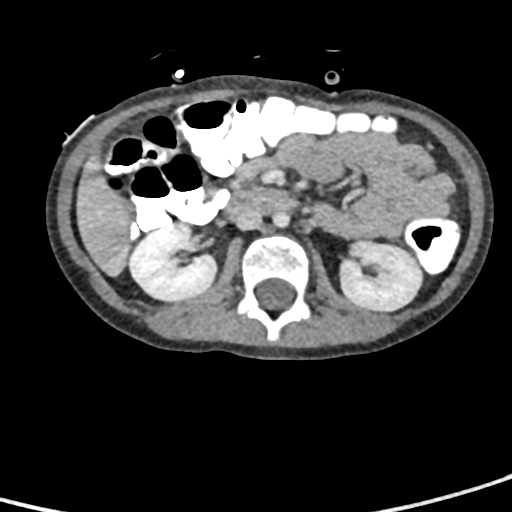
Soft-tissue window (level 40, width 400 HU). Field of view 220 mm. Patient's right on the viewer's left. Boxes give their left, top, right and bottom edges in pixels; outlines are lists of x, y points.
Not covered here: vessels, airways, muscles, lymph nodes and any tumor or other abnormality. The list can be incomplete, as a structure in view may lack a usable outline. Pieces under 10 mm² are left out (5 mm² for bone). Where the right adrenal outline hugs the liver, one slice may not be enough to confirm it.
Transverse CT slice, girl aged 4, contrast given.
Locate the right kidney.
Outline (176, 222) (188, 225) (191, 236) (186, 244) (169, 255) (170, 263) (177, 268) (186, 267) (207, 254) (214, 259) (216, 272) (210, 286) (202, 293) (187, 299) (163, 301) (149, 295) (136, 282) (130, 272) (129, 259) (144, 237); about 8.1 cm² on this slice.
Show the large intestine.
Outline (270, 95) (332, 113) (388, 113) (397, 120) (398, 127) (394, 133) (374, 130) (328, 134) (291, 132) (271, 153) (249, 157) (241, 163) (227, 181) (230, 188) (227, 202) (207, 225) (174, 220) (148, 231) (132, 244) (136, 206) (117, 193) (129, 186) (138, 169) (159, 166) (180, 151) (180, 136) (171, 117) (173, 109) (179, 104) (197, 100) (256, 99); left=404, top=217, right=460, bottom=274; left=407, top=129, right=421, bottom=142; about 32.9 cm² on this slice.
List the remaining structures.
Spinal canal: left=256, top=278, right=294, bottom=310
Liver: outline (97, 145) (100, 146) (101, 175) (105, 183) (135, 208) (135, 216) (130, 224) (127, 263) (115, 276) (105, 273) (94, 263) (82, 243) (78, 229) (79, 183) (84, 164); about 8.6 cm² on this slice
Gallbladder: left=130, top=121, right=141, bottom=134
Duodenum: outline (273, 188) (283, 190) (296, 197) (299, 202) (297, 211) (290, 212) (281, 209) (266, 214) (257, 210) (244, 210) (236, 216) (232, 223) (227, 222) (222, 227) (219, 227) (215, 223) (217, 215) (227, 206) (235, 191) (249, 190) (262, 192); about 3.2 cm² on this slice
Small intestine: outline (153, 115) (165, 115) (169, 118) (176, 132) (178, 150) (158, 164) (144, 164) (137, 167) (131, 173) (127, 185) (114, 191) (104, 175) (103, 161) (106, 151) (122, 133) (131, 136) (141, 135) (143, 122); outline (296, 133) (314, 136) (380, 133) (394, 136) (399, 144) (422, 145) (436, 162) (438, 170) (447, 173) (457, 187) (449, 198) (449, 214) (413, 217) (399, 236) (346, 240) (317, 226) (313, 206) (320, 201) (346, 213) (349, 205) (367, 190) (365, 171) (357, 163) (348, 164) (344, 176) (332, 183) (302, 176) (288, 166) (260, 170) (254, 178) (235, 178) (236, 171) (247, 160) (273, 154) (283, 140); about 29.1 cm² on this slice
Left kidney: outline (359, 240) (397, 246) (416, 261) (422, 273) (422, 281) (417, 293) (406, 305) (394, 311) (373, 311) (360, 307) (345, 296) (339, 279) (342, 260) (355, 260) (361, 273) (368, 277) (375, 277) (380, 272) (381, 266) (378, 262) (349, 253) (350, 244); about 8.0 cm² on this slice
Skeleton: outline (274, 236) (295, 242) (304, 252) (307, 260) (307, 280) (303, 288) (302, 300) (309, 314) (306, 318) (302, 317) (297, 321) (293, 320) (284, 324) (278, 330) (277, 337) (271, 340) (268, 338) (267, 327) (260, 320) (249, 317) (246, 312) (240, 313) (238, 308) (246, 295) (243, 275) (244, 256) (256, 240) with a hole (271, 276) (287, 280) (298, 291) (298, 297) (292, 307) (274, 322) (257, 306) (251, 290) (258, 281)
Outer skin contour: outline (222, 74) (295, 80) (329, 93) (358, 88) (387, 92) (434, 110) (471, 141) (489, 176) (493, 227) (487, 254) (473, 284) (442, 319) (404, 341) (377, 351) (290, 361) (155, 347) (119, 331) (84, 302) (62, 272) (46, 227) (48, 184) (66, 139) (85, 120) (127, 98) (147, 90) (178, 87) (198, 78)